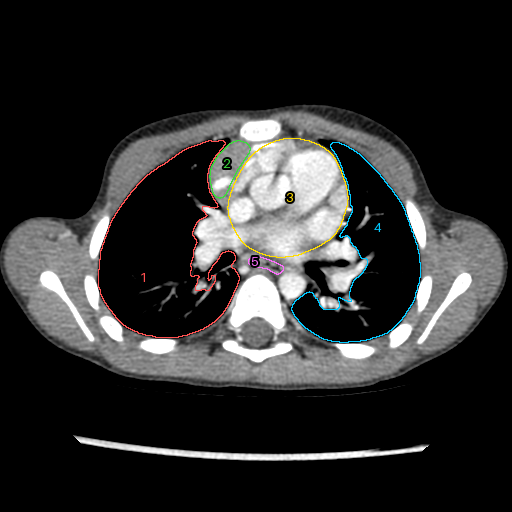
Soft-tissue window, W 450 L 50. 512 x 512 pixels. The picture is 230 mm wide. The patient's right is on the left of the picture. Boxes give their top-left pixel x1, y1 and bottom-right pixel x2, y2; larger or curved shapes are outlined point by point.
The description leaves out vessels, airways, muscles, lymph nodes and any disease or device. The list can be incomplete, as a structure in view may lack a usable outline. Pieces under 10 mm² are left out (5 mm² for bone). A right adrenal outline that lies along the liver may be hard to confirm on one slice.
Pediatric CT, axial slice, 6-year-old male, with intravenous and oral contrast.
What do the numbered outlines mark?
1: right lung
2: thymus
3: heart
4: left lung
5: esophagus
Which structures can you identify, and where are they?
[{"structure": "right lung", "location": ["outline [208, 140, 225, 142, 207, 174, 209, 191, 218, 206, 202, 207, 207, 215, 196, 223, 192, 232, 197, 242, 190, 274, 199, 276, 196, 290, 208, 290, 215, 280, 214, 275, 208, 280, 208, 272, 220, 254, 228, 250, 235, 255, 231, 266, 239, 276, 237, 286, 223, 313, 203, 329, 178, 337, 138, 333, 115, 317, 100, 294, 98, 269, 104, 238, 121, 204, 147, 174, 182, 150]"], "area": "about 35.4 cm² on this slice"},
{"structure": "thymus", "location": ["outline [236, 140, 246, 142, 249, 145, 250, 150, 237, 170, 226, 194, 223, 197, 219, 198, 216, 197, 212, 192, 209, 177, 210, 169, 217, 155, 229, 143]"], "area": "about 2.8 cm² on this slice"},
{"structure": "heart", "location": ["outline [283, 138, 309, 140, 328, 150, 341, 170, 348, 199, 341, 224, 329, 240, 298, 255, 276, 257, 259, 253, 240, 240, 230, 222, 227, 206, 236, 177, 248, 158, 262, 146]"], "area": "about 22.7 cm² on this slice"},
{"structure": "spinal canal", "location": ["x1=242 y1=318 x2=271 y2=346"]},
{"structure": "esophagus", "location": ["x1=248 y1=256 x2=283 y2=274"]},
{"structure": "left lung", "location": ["outline [332, 142, 344, 144, 359, 153, 392, 189, 405, 210, 419, 253, 419, 283, 405, 315, 387, 333, 360, 341, 323, 339, 305, 328, 291, 310, 294, 301, 309, 291, 324, 309, 336, 309, 338, 297, 350, 301, 352, 282, 367, 264, 350, 239, 346, 235, 339, 236, 352, 207, 342, 168, 330, 147]"], "area": "about 24.6 cm² on this slice"},
{"structure": "skeleton", "location": ["outline [48, 270, 52, 271, 58, 277, 66, 295, 76, 308, 83, 322, 93, 336, 94, 338, 92, 341, 88, 339, 82, 330, 68, 305, 54, 291, 48, 289, 41, 284, 40, 276, 43, 272]", "x1=84 y1=275 x2=98 y2=309", "x1=89 y1=216 x2=108 y2=258", "x1=100 y1=316 x2=122 y2=341", "x1=140 y1=339 x2=175 y2=353", "outline [228, 340, 232, 340, 236, 342, 239, 346, 249, 350, 269, 349, 274, 347, 278, 343, 288, 343, 290, 344, 291, 349, 284, 353, 270, 356, 257, 362, 248, 357, 237, 354, 224, 348, 223, 343]", "x1=230 y1=275 x2=284 y2=332", "x1=240 y1=120 x2=279 y2=141", "x1=336 y1=344 x2=374 y2=358", "x1=390 y1=323 x2=411 y2=347", "outline [408, 201, 411, 202, 417, 209, 424, 223, 426, 235, 425, 245, 423, 247, 420, 246, 408, 217, 406, 208]", "x1=417 y1=276 x2=431 y2=311", "outline [463, 272, 469, 274, 471, 278, 470, 284, 462, 293, 450, 302, 440, 314, 426, 338, 421, 343, 418, 343, 418, 339, 445, 299, 455, 279]"]},
{"structure": "outer skin contour", "location": ["outline [298, 104, 343, 108, 366, 116, 390, 130, 410, 150, 435, 197, 447, 207, 485, 224, 506, 249, 510, 257, 510, 275, 501, 292, 475, 328, 446, 352, 393, 379, 347, 389, 268, 391, 138, 380, 108, 371, 53, 344, 35, 328, 1, 284, 1, 237, 32, 218, 69, 217, 84, 211, 98, 191, 111, 153, 135, 130, 170, 116, 201, 110]"]}]